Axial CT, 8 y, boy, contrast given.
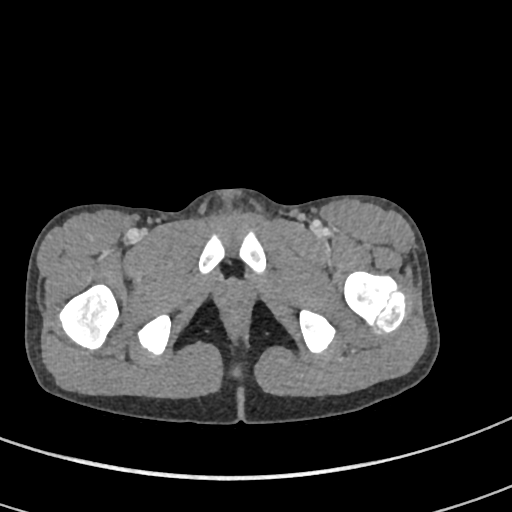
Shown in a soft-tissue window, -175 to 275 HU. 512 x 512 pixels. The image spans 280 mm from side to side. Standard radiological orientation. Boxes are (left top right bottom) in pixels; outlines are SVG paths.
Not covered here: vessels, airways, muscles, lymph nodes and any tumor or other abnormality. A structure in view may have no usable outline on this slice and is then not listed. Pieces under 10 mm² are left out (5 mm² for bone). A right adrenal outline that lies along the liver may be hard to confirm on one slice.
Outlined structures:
[{"structure": "prostate", "location": ["(215 278 254 310)"], "area": "3.3 cm²"},
{"structure": "right proximal femur", "location": ["outline M97 284H104L109 288L119 313L103 343L98 348L91 349L80 345L66 332L60 319V313L70 300Z"], "area": "7.9 cm²"},
{"structure": "left proximal femur", "location": ["outline M355 271L389 276L403 294V317L394 329L385 333L377 332L347 304L344 297V284L346 278Z"], "area": "8.3 cm²"},
{"structure": "other bones", "location": ["(138 315 170 354)", "(199 236 223 272)", "(240 233 265 272)", "(300 310 334 352)"]},
{"structure": "skin surface", "location": ["outline M224 188L253 190L289 205L329 196L363 194L383 198L402 208L415 223L429 261L439 346L427 374L408 391L352 413L272 425H194L137 419L71 403L43 389L32 372L24 344L28 264L42 229L55 216L76 206L118 204L168 211Z"]}]